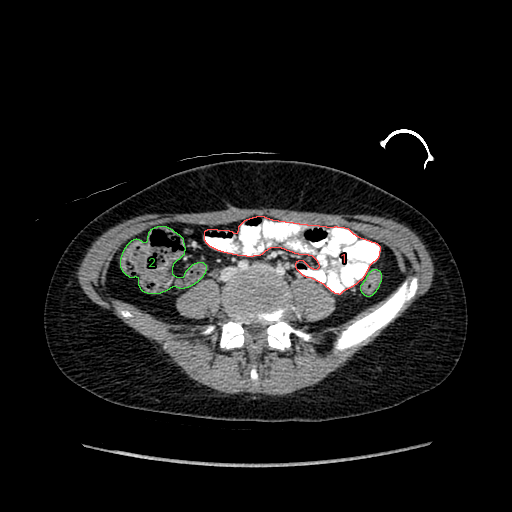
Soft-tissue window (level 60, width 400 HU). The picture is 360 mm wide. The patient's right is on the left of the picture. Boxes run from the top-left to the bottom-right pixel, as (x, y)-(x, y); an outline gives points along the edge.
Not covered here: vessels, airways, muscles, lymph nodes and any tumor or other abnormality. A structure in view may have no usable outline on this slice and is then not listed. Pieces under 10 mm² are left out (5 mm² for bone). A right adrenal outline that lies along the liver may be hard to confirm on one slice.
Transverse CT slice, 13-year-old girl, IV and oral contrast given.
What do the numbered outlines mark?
1: small intestine
2: large intestine
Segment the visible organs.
Large intestine: outline (157, 226) (166, 226) (183, 238) (184, 254) (172, 267) (172, 273) (175, 276) (182, 277) (194, 263) (203, 262) (206, 265) (205, 273) (197, 282) (184, 288) (173, 286) (160, 293) (147, 293) (140, 289) (137, 277) (129, 277) (122, 271) (120, 258) (126, 245) (136, 238) (145, 242) (150, 229); (360, 269)-(381, 296). Small intestine: outline (256, 216) (348, 228) (357, 236) (377, 243) (380, 246) (379, 256) (361, 280) (338, 294) (296, 269) (298, 260) (316, 269) (319, 265) (311, 255) (280, 247) (271, 247) (260, 255) (237, 255) (217, 250) (204, 240) (207, 229) (236, 233) (244, 220). The bones are at (220, 322)-(244, 348); (251, 370)-(257, 378); (263, 310)-(282, 322); outline (280, 321) (288, 325) (294, 331) (299, 331) (304, 334) (307, 334) (309, 336) (308, 339) (306, 340) (298, 335) (295, 331) (291, 331) (288, 335) (290, 342) (290, 345) (288, 347) (285, 347) (282, 350) (273, 348) (268, 344) (267, 329) (271, 325); outline (414, 278) (416, 279) (417, 286) (413, 295) (404, 300) (401, 307) (387, 323) (354, 345) (344, 348) (337, 346) (338, 341) (345, 330) (358, 320) (381, 307) (404, 284) (406, 285) (405, 297) (407, 298) (410, 283). Skin surface: outline (233, 158) (293, 160) (347, 172) (406, 202) (435, 227) (455, 261) (467, 306) (467, 329) (461, 354) (451, 372) (438, 385) (399, 405) (365, 415) (329, 421) (248, 423) (123, 407) (86, 391) (60, 370) (46, 340) (44, 307) (54, 270) (73, 238) (98, 215) (151, 184) (194, 166).